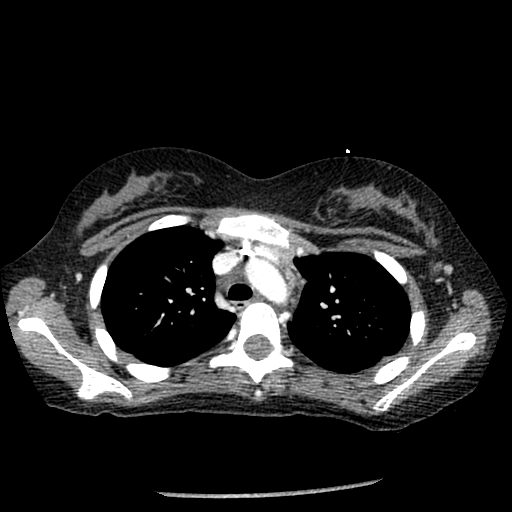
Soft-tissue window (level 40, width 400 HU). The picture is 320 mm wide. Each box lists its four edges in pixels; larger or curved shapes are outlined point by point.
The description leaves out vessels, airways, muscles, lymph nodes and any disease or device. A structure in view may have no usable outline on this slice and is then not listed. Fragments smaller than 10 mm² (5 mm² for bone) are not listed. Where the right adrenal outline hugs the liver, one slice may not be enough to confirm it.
Pediatric CT, axial slice, 12-year-old girl, IV and oral contrast given.
Anatomy:
[{"structure": "right breast", "location": ["outline (160, 168) (174, 168) (188, 174) (191, 178) (184, 187) (171, 194) (112, 218) (100, 220) (81, 232) (77, 230) (84, 208) (100, 189) (110, 185) (115, 189) (129, 171) (143, 173)"]},
{"structure": "right lung", "location": ["outline (178, 226) (198, 230) (220, 244) (211, 258) (213, 303) (235, 318) (227, 332) (212, 345) (178, 363) (159, 365) (141, 359) (114, 340) (102, 312) (102, 292) (112, 263) (125, 248) (150, 232) with a hole (190, 284) (196, 293) (191, 297) (184, 291) with a hole (162, 311) (166, 314) (153, 329) (154, 319)"]},
{"structure": "esophagus", "location": ["left=234, top=301, right=250, bottom=310"]},
{"structure": "spinal canal", "location": ["outline (255, 334) (265, 335) (273, 345) (273, 350) (270, 355) (261, 360) (253, 359) (247, 356) (244, 352) (244, 341)"]},
{"structure": "left lung", "location": ["outline (328, 254) (358, 254) (369, 258) (397, 283) (407, 299) (409, 324) (401, 345) (396, 351) (381, 355) (361, 369) (335, 371) (320, 365) (292, 340) (288, 331) (308, 283) (296, 265) (296, 259) (308, 256) (321, 258) with a hole (330, 283) (337, 288) (333, 294) (327, 290) with a hole (320, 301) (328, 304) (326, 310) (319, 306) with a hole (333, 313) (342, 316) (336, 321) (335, 328) (329, 319)"]},
{"structure": "left breast", "location": ["outline (371, 183) (392, 194) (406, 191) (413, 195) (423, 206) (436, 234) (438, 245) (427, 244) (406, 219) (388, 209) (374, 208) (354, 215) (333, 216) (324, 208) (324, 198) (333, 188)"]},
{"structure": "skeleton", "location": ["outline (29, 317) (38, 317) (41, 319) (66, 352) (89, 368) (118, 381) (130, 392) (130, 397) (126, 397) (118, 391) (108, 390) (102, 391) (90, 398) (80, 396) (78, 392) (83, 381) (83, 376) (80, 369) (65, 355) (59, 352) (43, 334) (31, 330) (26, 332) (19, 327) (18, 322) (23, 318)", "outline (104, 265) (106, 267) (105, 279) (101, 288) (98, 302) (95, 307) (92, 307) (89, 296) (90, 286) (96, 272) (99, 268)", "outline (97, 328) (105, 330) (110, 336) (115, 348) (115, 360) (109, 358) (104, 353) (98, 343) (95, 335) (95, 331)", "outline (133, 363) (146, 364) (160, 368) (165, 368) (167, 369) (167, 376) (159, 381) (145, 382) (133, 375) (127, 368) (129, 364)", "outline (170, 215) (182, 216) (185, 217) (186, 220) (184, 223) (177, 225) (149, 229) (149, 227) (155, 221)", "outline (255, 303) (268, 305) (273, 310) (278, 320) (280, 353) (292, 363) (290, 366) (279, 367) (265, 373) (258, 382) (254, 381) (245, 370) (236, 365) (216, 365) (214, 367) (210, 365) (210, 361) (213, 358) (233, 351) (231, 346) (237, 341) (240, 333) (241, 314) (249, 305) with a hole (258, 333) (267, 337) (274, 349) (266, 358) (256, 361) (247, 356) (243, 350) (243, 343) (249, 336)", "outline (243, 215) (259, 215) (273, 220) (288, 232) (288, 241) (286, 243) (277, 239) (251, 239) (233, 236) (218, 231) (220, 222) (223, 218) (238, 217)", "outline (401, 357) (406, 357) (408, 359) (408, 362) (406, 366) (396, 376) (383, 383) (378, 383) (374, 380) (376, 374) (382, 367)", "outline (375, 252) (380, 252) (393, 258) (405, 272) (406, 280) (404, 282) (400, 282) (396, 279) (376, 259)", "outline (463, 332) (472, 333) (475, 336) (475, 342) (469, 349) (455, 350) (437, 359) (407, 387) (397, 394) (385, 409) (375, 408) (376, 404) (384, 396) (407, 381) (426, 362) (438, 354) (449, 343) (452, 338) (459, 333)", "outline (419, 311) (421, 311) (424, 315) (424, 329) (420, 340) (416, 344) (414, 344) (411, 335) (410, 323) (412, 315) (415, 312)"]},
{"structure": "outer skin contour", "location": ["outline (163, 146) (202, 152) (259, 178) (315, 160) (360, 156) (398, 166) (422, 181) (450, 211) (503, 295) (505, 306) (501, 326) (473, 388) (448, 407) (399, 431) (372, 431) (339, 419) (307, 415) (259, 417) (183, 412) (122, 417) (72, 413) (50, 404) (32, 379) (14, 339) (1, 297) (1, 268) (40, 241) (68, 195) (91, 171) (122, 154)"]}]